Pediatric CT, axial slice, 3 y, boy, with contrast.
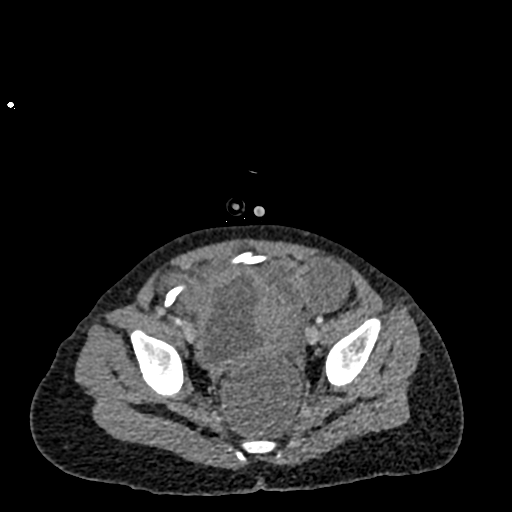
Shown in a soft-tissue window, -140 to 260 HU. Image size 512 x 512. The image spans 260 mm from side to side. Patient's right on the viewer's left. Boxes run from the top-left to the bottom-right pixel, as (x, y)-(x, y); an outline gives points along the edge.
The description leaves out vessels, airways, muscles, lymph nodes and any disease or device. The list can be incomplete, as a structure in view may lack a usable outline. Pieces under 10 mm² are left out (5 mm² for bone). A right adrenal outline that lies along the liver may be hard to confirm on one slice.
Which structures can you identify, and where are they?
| Organ or tissue | Where |
|---|---|
| Small intestine | outline (244, 249) (277, 257) (329, 261) (340, 267) (349, 278) (347, 298) (340, 308) (328, 314) (314, 315) (293, 304) (274, 305) (266, 311) (268, 283) (256, 269) (247, 265) (226, 269) (207, 282) (197, 318) (176, 313) (158, 297) (158, 281) (167, 269) (184, 270) (196, 262) (213, 260) |
| Urinary bladder | outline (237, 267) (251, 268) (263, 278) (266, 284) (263, 306) (265, 325) (283, 338) (286, 345) (279, 350) (265, 351) (225, 367) (210, 369) (204, 367) (195, 356) (197, 325) (206, 288) (215, 277) |
| Rectum | outline (269, 352) (281, 352) (297, 366) (303, 383) (301, 401) (293, 423) (283, 437) (276, 440) (246, 439) (229, 426) (223, 415) (219, 383) (231, 366) |
| Large intestine | outline (284, 305) (294, 306) (304, 310) (312, 317) (302, 333) (305, 346) (303, 369) (284, 351) (288, 346) (288, 340) (267, 326) (265, 315) (271, 309) |
| Skeleton | (131, 330)-(183, 395); (243, 441)-(274, 452); outline (372, 318) (379, 321) (379, 330) (367, 360) (351, 381) (343, 385) (333, 384) (326, 374) (326, 360) (328, 354) (341, 339) (357, 329) (365, 321) |
| Outer skin contour | outline (250, 216) (304, 229) (345, 246) (398, 283) (414, 299) (439, 333) (459, 386) (463, 429) (452, 457) (440, 467) (422, 473) (375, 477) (317, 489) (230, 495) (153, 493) (77, 477) (51, 463) (33, 439) (30, 408) (38, 384) (67, 336) (113, 284) (158, 247) (183, 234) |